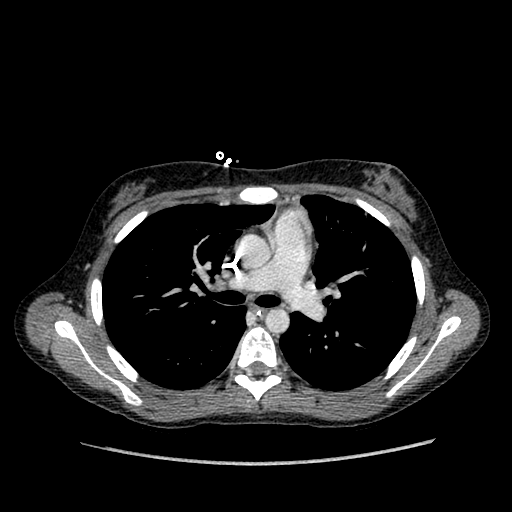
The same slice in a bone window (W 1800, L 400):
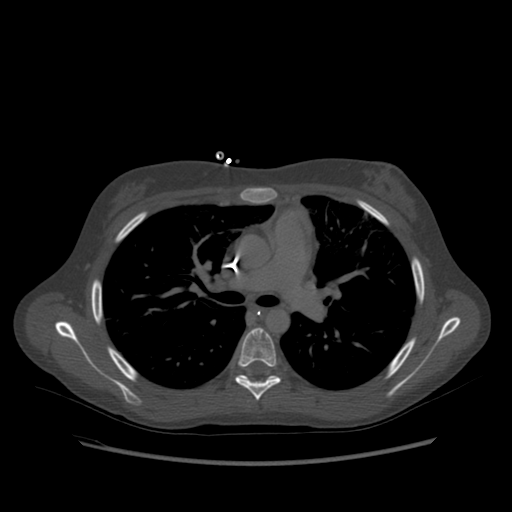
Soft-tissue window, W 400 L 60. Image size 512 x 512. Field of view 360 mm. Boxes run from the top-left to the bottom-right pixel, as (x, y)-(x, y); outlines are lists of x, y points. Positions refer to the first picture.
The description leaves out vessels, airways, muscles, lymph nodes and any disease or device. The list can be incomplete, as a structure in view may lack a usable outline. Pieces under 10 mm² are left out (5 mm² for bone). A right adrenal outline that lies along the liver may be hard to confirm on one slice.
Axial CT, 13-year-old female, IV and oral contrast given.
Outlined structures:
| Organ or tissue | Where |
|---|---|
| Spinal canal | (248, 362)-(266, 377) |
| Right lung | outline (189, 204) (270, 204) (273, 212) (261, 223) (241, 230) (227, 248) (218, 273) (210, 273) (212, 263) (209, 260) (200, 262) (197, 256) (199, 245) (193, 246) (191, 258) (194, 266) (191, 272) (204, 288) (209, 292) (232, 290) (243, 296) (245, 329) (228, 363) (216, 376) (197, 387) (174, 389) (146, 379) (113, 344) (104, 318) (102, 281) (115, 249) (139, 224) (161, 210) with a hole (193, 282) (204, 290) (205, 296) (189, 290) with a hole (173, 287) (182, 290) (170, 296) (163, 295) |
| Left lung | outline (306, 196) (326, 196) (351, 204) (362, 210) (365, 218) (369, 216) (381, 223) (403, 248) (413, 278) (415, 305) (405, 340) (382, 370) (348, 389) (324, 389) (314, 385) (293, 369) (280, 346) (280, 339) (289, 328) (293, 313) (322, 322) (328, 314) (325, 300) (338, 300) (342, 296) (339, 286) (356, 276) (365, 276) (368, 269) (354, 269) (321, 287) (317, 285) (313, 269) (320, 243) (310, 212) (301, 201) |
| Esophagus | (252, 308)-(266, 319) |
| Right breast | outline (166, 163) (191, 166) (197, 173) (197, 179) (191, 185) (159, 191) (129, 205) (110, 221) (102, 235) (96, 239) (89, 239) (84, 235) (84, 225) (92, 207) (113, 181) (133, 170) |
| Left breast | outline (328, 159) (382, 162) (398, 168) (424, 199) (431, 218) (429, 227) (425, 230) (415, 228) (395, 208) (366, 191) (322, 179) (316, 171) (316, 165) (319, 161) |
| Skeleton | outline (64, 320) (72, 326) (79, 342) (96, 367) (106, 375) (125, 385) (141, 400) (139, 404) (136, 405) (126, 401) (119, 387) (97, 371) (87, 361) (79, 346) (73, 340) (66, 337) (62, 337) (56, 331) (54, 324) (57, 321); (90, 280)-(102, 323); outline (109, 347) (115, 350) (135, 371) (136, 375) (134, 380) (128, 379) (118, 369) (108, 353) (107, 349); outline (141, 212) (146, 213) (145, 217) (119, 241) (116, 241) (115, 237) (118, 232) (134, 216); outline (239, 374) (247, 376) (251, 381) (264, 381) (268, 376) (276, 375) (280, 378) (280, 381) (277, 384) (268, 388) (257, 400) (247, 388) (240, 385) (234, 379); (238, 327)-(276, 367); (240, 187)-(277, 203); outline (357, 200) (364, 201) (375, 208) (386, 217) (389, 223) (387, 225) (385, 224) (366, 211) (358, 204); outline (452, 316) (457, 316) (460, 319) (459, 325) (450, 334) (443, 337) (433, 348) (427, 359) (418, 370) (393, 394) (388, 396) (386, 394) (398, 382) (410, 374) (420, 364) (435, 343) (443, 323); outline (412, 338) (415, 339) (415, 343) (409, 355) (401, 366) (391, 376) (386, 377) (391, 362) (403, 346); (412, 257)-(425, 302) |
| Outer skin contour | outline (330, 158) (382, 162) (399, 169) (426, 201) (451, 257) (487, 303) (489, 329) (482, 345) (452, 377) (419, 401) (379, 421) (354, 427) (252, 423) (162, 429) (136, 423) (82, 399) (36, 364) (22, 349) (14, 327) (18, 306) (33, 289) (62, 267) (74, 249) (97, 198) (121, 175) (145, 166) (179, 161) (216, 160) (223, 170) (231, 171) (238, 166) (267, 169) |